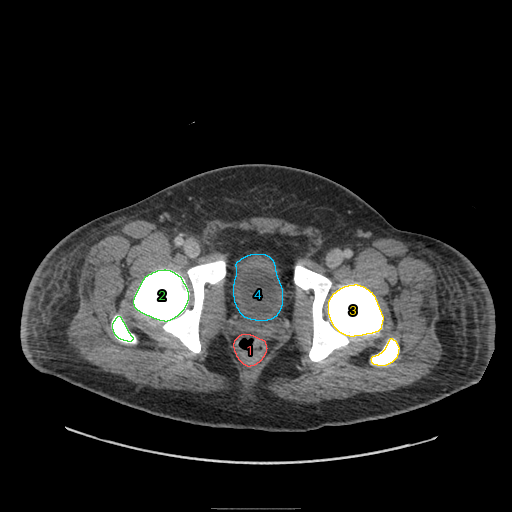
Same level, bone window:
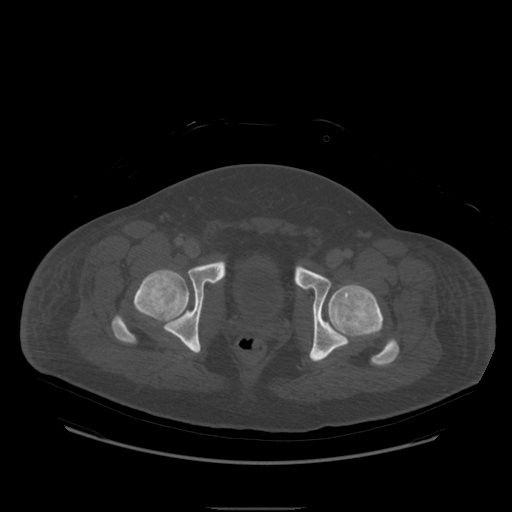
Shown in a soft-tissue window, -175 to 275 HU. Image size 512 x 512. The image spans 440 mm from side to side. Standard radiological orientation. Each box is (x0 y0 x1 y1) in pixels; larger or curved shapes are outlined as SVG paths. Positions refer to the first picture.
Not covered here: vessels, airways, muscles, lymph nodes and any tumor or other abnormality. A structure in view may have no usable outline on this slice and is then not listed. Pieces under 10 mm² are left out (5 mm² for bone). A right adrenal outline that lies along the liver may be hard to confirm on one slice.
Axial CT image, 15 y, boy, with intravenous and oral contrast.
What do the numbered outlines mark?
1: rectum
2: right femoral head
3: left femoral head
4: urinary bladder
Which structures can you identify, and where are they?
- Right femoral head: outline M117 316L121 317L128 331L133 337L131 341L120 339L114 334L112 329V323Z; (133 269 188 321)
- Urinary bladder: outline M250 254H265L273 260L275 265L276 274L282 288V305L277 315L271 319L255 320L244 317L234 302L235 264L241 258Z
- Rectum: (233 334 267 366)
- Left femoral head: (328 284 383 336); outline M390 338L395 340L399 347L397 357L392 362L386 365L373 364L370 359L371 357L380 353L385 348Z
- Other bones: outline M220 260L225 264V275L216 283L212 284L206 282L203 286L204 298L198 323L200 350L194 353L177 337L167 332L163 326L168 321L177 317L185 309H193L194 292L192 282L187 273L188 270L202 264Z; outline M298 265L322 275L331 282L322 306V319L324 321H329L332 326L349 341L345 346L334 349L320 361H313L309 357V351L313 341L312 304L314 300V290L312 288L303 289L295 283V268Z
- Outer skin contour: outline M239 164H274L323 176L350 190L396 228L439 240L465 256L487 285L495 313L493 349L480 377L472 385L434 403L390 417L306 431H266L210 427L159 417L44 373L28 361L20 340L22 308L30 281L51 249L68 234L100 216L134 204L192 176Z